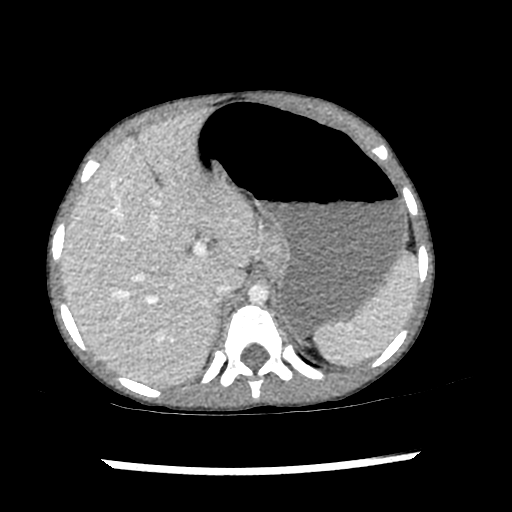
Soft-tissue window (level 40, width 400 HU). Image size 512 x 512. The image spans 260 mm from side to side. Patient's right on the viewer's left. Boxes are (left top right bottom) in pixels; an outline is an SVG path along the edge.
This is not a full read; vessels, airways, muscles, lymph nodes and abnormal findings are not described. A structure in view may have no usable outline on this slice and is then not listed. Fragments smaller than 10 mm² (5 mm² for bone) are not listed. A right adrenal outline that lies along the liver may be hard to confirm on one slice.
Axial CT, female aged 5, IV contrast given.
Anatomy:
[{"structure": "liver", "location": ["outline M203 106L212 108L200 122L195 135L199 168L209 180L232 188L248 205L255 219L256 248L241 283L219 284L212 291L219 299L216 325L202 369L176 385H151L115 370L89 346L68 305L60 261L72 209L107 157L136 132Z"]},
{"structure": "stomach", "location": ["outline M236 100L281 106L342 128L385 169L405 208V243L377 290L350 314L321 325L306 335H297L289 327L278 304L280 282L287 264L280 229L250 196L209 177L198 157L197 141L203 124L215 108Z"]},
{"structure": "right adrenal gland", "location": ["(218 303 222 337)"]},
{"structure": "spinal canal", "location": ["(241 344 268 367)"]},
{"structure": "pancreas", "location": ["(261 223 284 277)"]},
{"structure": "spleen", "location": ["outline M407 254L416 260V295L405 323L374 356L350 365L330 361L320 351L315 333L345 320L366 305Z"]},
{"structure": "skeleton", "location": ["(52 224 64 259)", "outline M63 304L67 307L73 318L85 349H82L73 340L64 325L61 317V306Z", "(81 160 99 181)", "outline M122 377H126L138 383H142L152 389L157 390L159 394L155 397H149L134 392L128 389L120 382L119 378Z", "outline M243 307L265 310L271 316L281 338V351L283 352L290 345L305 364L322 374L321 378L313 379L302 374L281 354L279 358L291 372V377L286 380L273 371L260 375L258 372L270 358V354L263 345L253 341L242 349L239 358L251 370V375L240 373L230 384L223 385L220 380L228 366L229 361L226 356L216 375L204 383L203 377L215 353L220 351L226 354L225 342L230 322L233 315Z", "(249 380 262 397)", "(372 145 387 159)", "outline M404 330L406 335L400 346L385 361L379 365L373 366V363L382 354L393 339L401 331Z", "(403 187 417 214)", "(417 246 428 281)"]},
{"structure": "outer skin contour", "location": ["outline M248 92H289L326 100L354 113L385 139L419 196L431 235L434 280L425 320L414 342L395 365L360 391L337 401L301 407L203 412H181L137 403L112 391L91 375L60 334L46 281V255L52 222L85 154L122 119L150 106L179 98Z"]}]